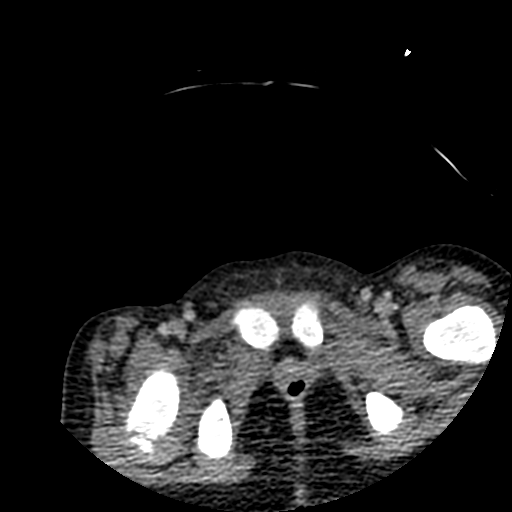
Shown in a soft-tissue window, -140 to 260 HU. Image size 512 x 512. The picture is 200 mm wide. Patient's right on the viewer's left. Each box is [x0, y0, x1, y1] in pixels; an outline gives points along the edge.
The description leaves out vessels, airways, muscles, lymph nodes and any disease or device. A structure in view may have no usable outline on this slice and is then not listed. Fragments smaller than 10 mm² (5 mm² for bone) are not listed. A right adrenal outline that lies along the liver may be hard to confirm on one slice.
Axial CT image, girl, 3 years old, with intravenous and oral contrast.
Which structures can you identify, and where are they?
[{"structure": "right proximal femur", "location": ["outline 156,371 167,371 175,378 178,386 178,404 172,424 150,453 140,449 133,442 126,429 126,421 140,385 149,374"]},
{"structure": "rectum", "location": ["[278, 366, 310, 410]"]},
{"structure": "left proximal femur", "location": ["outline 470,305 478,306 491,321 495,343 489,359 483,363 469,363 444,359 428,351 424,347 423,338 429,325 458,308"]},
{"structure": "other bones", "location": ["[198, 400, 232, 458]", "[234, 308, 277, 347]", "[292, 305, 322, 345]", "[366, 392, 402, 433]"]},
{"structure": "skin surface", "location": ["outline 436,244 470,248 509,270 506,305 510,305 510,309 479,380 453,418 408,461 360,489 318,505 302,503 293,510 232,511 197,507 151,489 114,469 93,453 64,420 62,380 68,352 78,331 102,312 170,300 211,270 238,260 284,252 311,252 357,268 376,268"]}]